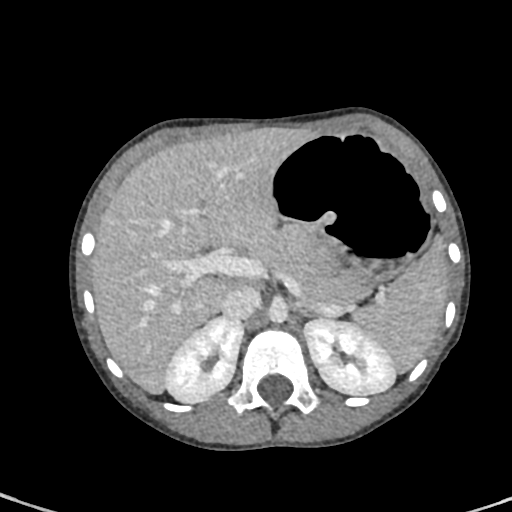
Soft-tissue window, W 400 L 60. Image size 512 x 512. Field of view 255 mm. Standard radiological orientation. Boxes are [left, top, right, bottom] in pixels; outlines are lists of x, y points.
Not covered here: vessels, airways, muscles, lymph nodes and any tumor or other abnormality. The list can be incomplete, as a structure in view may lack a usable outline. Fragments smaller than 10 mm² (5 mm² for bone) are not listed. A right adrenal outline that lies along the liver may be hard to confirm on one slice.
Transverse CT slice, 5 y, male, contrast given.
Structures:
- Spinal canal: outline 269,375 283,376 290,381 292,386 292,392 286,400 279,403 270,403 260,395 259,384 263,378
- Liver: outline 260,128 317,131 290,150 269,177 269,197 276,223 259,249 263,264 261,279 255,287 241,286 222,295 219,310 189,332 171,352 162,373 162,390 157,394 150,393 131,379 114,360 98,321 91,276 102,220 128,175 149,158 185,142; 80.9 cm²
- Spleen: outline 437,234 442,238 445,253 445,307 421,358 404,372 398,373 390,354 353,321 352,314 374,303 424,255; 16.3 cm²
- Stomach: outline 338,132 371,136 397,155 418,179 433,215 434,229 427,246 394,277 372,277 345,258 316,224 282,217 277,212 271,196 271,181 280,162 308,140; 39.5 cm²
- Pancreas: outline 290,224 309,225 317,229 306,250 309,267 316,275 322,278 334,278 349,269 354,269 371,278 376,283 374,289 350,304 324,304 308,299 300,284 291,275 268,267 261,256 262,250 274,232; 10.2 cm²
- Small intestine: outline 318,234 323,235 330,242 339,255 350,263 348,267 337,275 318,275 310,265 308,258 308,249 311,241; 2.9 cm²
- Right kidney: outline 222,315 239,320 244,327 233,375 225,387 215,395 198,402 183,403 174,398 166,388 164,380 168,363 188,336 202,328 210,319; 11.9 cm²
- Left kidney: outline 317,318 346,321 360,328 391,359 396,374 393,384 383,391 365,395 347,394 328,385 310,355 303,331 309,320; 12.5 cm²
- Bones: [82, 233, 94, 254]; [84, 291, 94, 312]; [107, 359, 122, 377]; [164, 403, 190, 412]; outline 269,330 289,334 300,347 307,371 307,381 317,399 315,406 307,413 296,405 286,403 294,390 293,384 288,377 278,372 268,372 257,383 256,390 267,404 266,406 245,408 239,413 228,402 242,385 244,358 248,346 257,335; [346, 397, 368, 406]; [409, 360, 426, 380]; [432, 191, 446, 211]; [446, 302, 455, 326]; [448, 243, 460, 262]
- Skin surface: outline 345,107 374,110 405,127 433,158 453,193 465,228 470,271 467,311 457,341 426,389 409,407 372,431 344,443 323,447 227,451 190,445 154,429 128,411 107,389 88,359 74,324 69,292 69,252 74,225 88,190 119,148 146,128 163,121 189,117 271,118